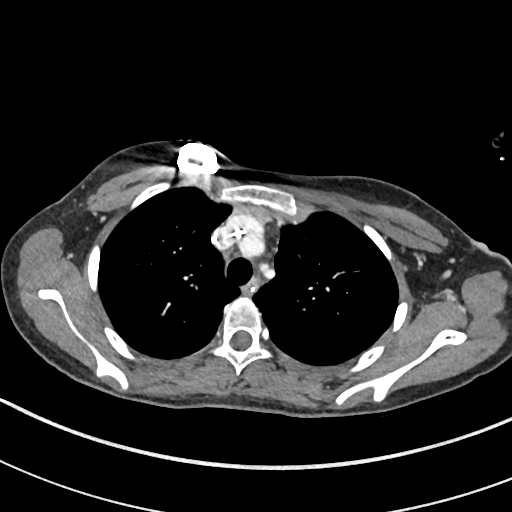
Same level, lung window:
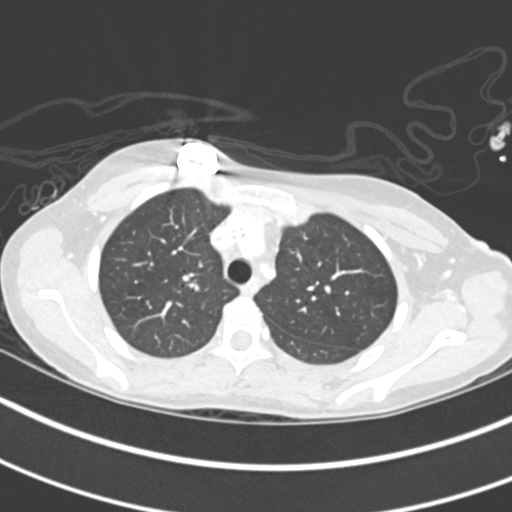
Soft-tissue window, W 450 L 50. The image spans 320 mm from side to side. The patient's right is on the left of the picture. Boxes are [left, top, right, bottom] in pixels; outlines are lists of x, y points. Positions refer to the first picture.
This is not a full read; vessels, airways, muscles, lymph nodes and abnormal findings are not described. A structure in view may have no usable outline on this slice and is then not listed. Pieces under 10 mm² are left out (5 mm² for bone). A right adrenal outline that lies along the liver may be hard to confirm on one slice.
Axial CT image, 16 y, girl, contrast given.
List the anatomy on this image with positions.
- Right lung: outline 174,188 196,188 215,204 230,208 228,215 209,233 209,242 221,256 225,278 230,263 238,258 243,260 243,282 237,286 239,294 224,305 213,336 202,347 180,357 155,357 134,348 116,330 100,296 98,272 102,249 120,222 147,200 with a hole 167,301 172,304 162,317 159,314
- Spinal canal: [231, 330, 251, 350]
- Thymus: outline 235,203 244,203 266,207 272,211 274,217 271,220 266,221 249,213 232,214
- Esophagus: [241, 276, 260, 296]
- Left lung: outline 317,212 335,214 361,231 384,256 397,285 397,304 384,331 352,357 339,363 319,365 301,361 282,350 270,336 258,306 258,291 276,276 274,259 282,229 302,224
- Skeleton: outline 41,289 54,289 58,291 62,297 65,310 75,329 106,360 123,373 127,381 127,387 125,389 114,377 110,375 99,376 96,373 97,362 93,352 70,327 59,303 54,299 43,299 38,295 38,292; [87, 246, 99, 290]; outline 105,328 111,329 119,336 126,345 127,350 132,355 132,358 128,358 122,355 115,349 107,338 104,330; outline 162,183 168,184 168,187 148,197 137,205 133,207 132,206 134,200 146,188; outline 243,297 251,301 259,314 259,324 261,328 258,339 259,347 267,351 269,356 264,358 259,357 249,362 237,374 234,365 227,358 216,355 214,350 223,343 226,306 with a hole 239,329 244,329 251,334 252,344 245,351 237,352 230,347 228,342 232,334; outline 238,186 262,186 273,190 286,192 294,200 296,208 295,213 283,213 267,204 256,204 248,200 237,202 224,201 226,196 224,194 221,196 223,190 225,188; outline 445,329 461,332 466,336 466,338 460,344 446,344 439,347 426,358 404,372 388,388 382,399 378,401 375,400 374,388 372,386 368,386 354,392 340,404 336,402 338,396 347,389 384,376 417,359 429,347 434,338; outline 378,346 382,346 383,350 372,363 360,370 352,371 352,369 358,363 359,359 364,353; outline 365,226 369,226 372,228 382,238 390,252 391,256 389,258 366,233 364,230; [393, 303, 407, 331]
- Outer skin contour: outline 158,140 201,142 244,168 315,177 364,176 394,184 418,196 469,236 510,258 510,360 462,387 406,407 370,415 319,419 236,408 168,409 114,397 67,377 45,361 12,322 1,300 1,250 33,216 67,194 109,156 137,144